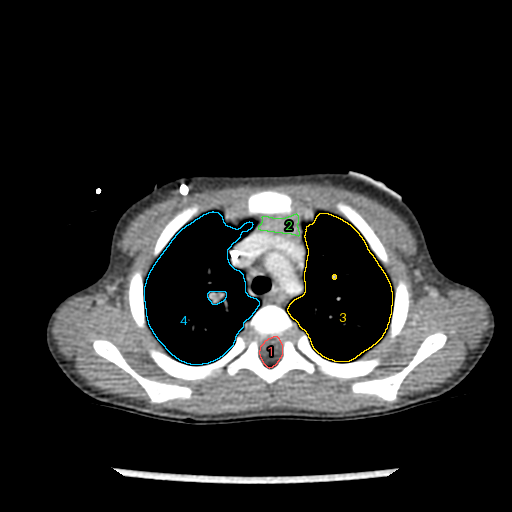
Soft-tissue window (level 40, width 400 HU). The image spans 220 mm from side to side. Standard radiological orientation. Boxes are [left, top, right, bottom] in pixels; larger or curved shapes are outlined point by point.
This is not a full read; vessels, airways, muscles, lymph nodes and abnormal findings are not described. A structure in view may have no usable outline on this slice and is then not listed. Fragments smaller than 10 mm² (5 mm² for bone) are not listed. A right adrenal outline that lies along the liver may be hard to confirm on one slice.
CT, axial slice, boy, younger than 2 years, IV contrast given.
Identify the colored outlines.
1: vertebral canal
2: thymus
3: left lung
4: right lung
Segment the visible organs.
[{"structure": "vertebral canal", "location": ["[259, 336, 282, 368]"]},
{"structure": "right lung", "location": ["outline 212,211 218,212 226,225 236,229 252,222 252,227 243,231 227,250 227,258 243,274 245,291 256,298 259,305 222,356 208,363 190,364 172,355 150,328 144,286 153,265 175,235 195,219 with a hole 210,291 224,291 226,296 213,304 207,296"]},
{"structure": "left lung", "location": ["outline 319,213 336,216 359,233 391,286 391,314 385,332 375,344 349,361 334,361 318,353 306,332 287,311 289,304 305,291 304,271 308,254 305,229"]},
{"structure": "thymus", "location": ["[258, 213, 299, 236]"]},
{"structure": "esophagus", "location": ["[270, 288, 286, 303]"]},
{"structure": "bone", "location": ["outline 96,340 105,340 111,343 118,350 130,368 141,377 159,383 186,387 191,391 189,397 175,397 161,402 152,401 146,390 131,374 96,352 93,347 93,344", "[129, 273, 143, 326]", "outline 239,337 244,342 244,347 242,350 223,365 212,370 208,375 199,379 184,379 171,375 165,371 152,356 152,351 155,351 167,356 176,362 187,366 207,366 217,362 225,356 235,345", "outline 193,208 195,208 196,210 174,232 161,249 156,253 155,247 157,241 166,226 178,215 188,209", "outline 288,341 293,345 295,351 312,365 313,371 311,373 304,369 294,368 288,370 273,381 268,382 248,368 240,368 232,375 228,372 229,366 248,349 252,342 255,342 257,345 257,356 262,365 269,370 273,369 281,361 284,355 284,344", "[248, 192, 291, 213]", "[251, 305, 291, 334]", "outline 302,336 306,337 311,349 318,356 328,362 335,364 348,364 358,361 376,360 377,364 369,372 360,376 342,378 330,375 324,372 316,362 298,347 298,341", "outline 340,205 347,206 350,208 360,216 368,225 383,246 387,257 385,261 372,248 362,232 339,208", "outline 435,333 442,333 446,337 444,344 408,372 401,381 394,399 386,400 376,394 360,392 356,393 353,390 352,387 356,383 383,379 402,371 414,358 424,340 428,336", "[392, 283, 408, 336]"]},
{"structure": "body surface (skin)", "location": ["outline 340,172 368,176 395,192 415,217 437,266 450,278 477,293 489,308 492,318 489,342 472,369 453,388 424,404 376,417 203,424 155,419 107,406 79,389 60,368 48,342 51,318 66,299 101,274 108,261 118,222 142,197 166,183 188,177"]}]